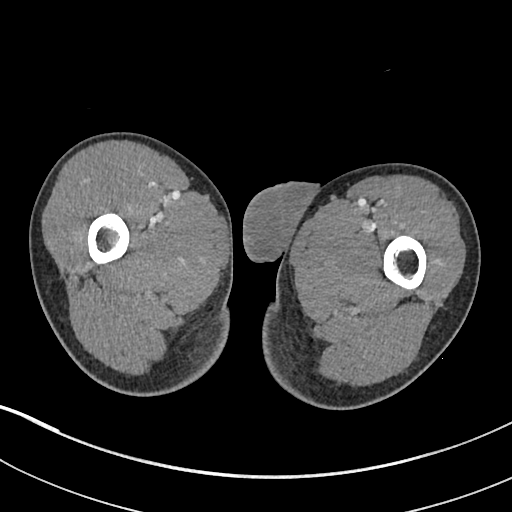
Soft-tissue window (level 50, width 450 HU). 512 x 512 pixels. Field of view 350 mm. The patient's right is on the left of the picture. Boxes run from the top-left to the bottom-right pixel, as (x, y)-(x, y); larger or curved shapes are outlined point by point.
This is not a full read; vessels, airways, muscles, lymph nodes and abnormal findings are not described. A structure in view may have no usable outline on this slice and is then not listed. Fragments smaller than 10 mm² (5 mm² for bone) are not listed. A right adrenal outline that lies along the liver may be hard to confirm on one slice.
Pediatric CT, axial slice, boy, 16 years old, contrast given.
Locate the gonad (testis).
Outline (289, 182) (311, 182) (320, 185) (303, 210) (281, 254) (271, 262) (253, 261) (248, 256) (243, 241) (246, 209) (262, 190).
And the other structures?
Bones: outline (104, 214) (115, 214) (123, 221) (129, 233) (129, 241) (125, 251) (119, 257) (105, 263) (97, 263) (91, 257) (88, 250) (88, 230) (93, 221); outline (399, 236) (408, 236) (416, 240) (425, 252) (425, 272) (423, 278) (416, 287) (410, 289) (395, 283) (384, 272) (384, 253) (386, 248)
Skin surface: outline (112, 132) (142, 134) (183, 155) (216, 187) (236, 223) (257, 194) (284, 182) (327, 182) (358, 168) (385, 163) (412, 164) (439, 174) (465, 200) (479, 239) (477, 287) (463, 323) (439, 356) (418, 377) (391, 396) (354, 409) (326, 409) (306, 403) (275, 379) (263, 352) (262, 328) (277, 285) (276, 271) (270, 264) (250, 260) (240, 249) (243, 247) (241, 224) (237, 227) (233, 224) (233, 250) (238, 249) (233, 260) (229, 291) (228, 334) (212, 365) (191, 383) (161, 395) (129, 395) (98, 383) (70, 357) (46, 318) (32, 276) (28, 232) (36, 198) (56, 162) (79, 142)